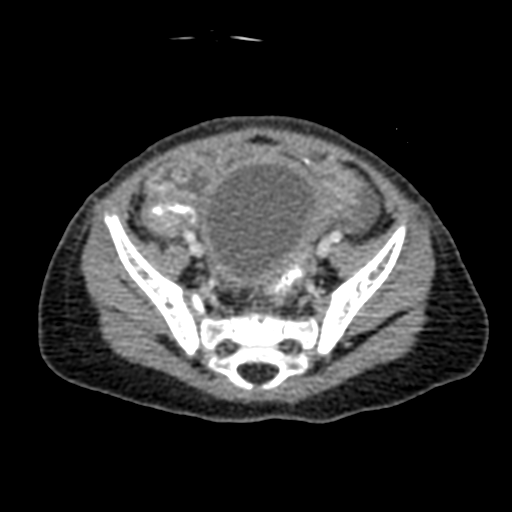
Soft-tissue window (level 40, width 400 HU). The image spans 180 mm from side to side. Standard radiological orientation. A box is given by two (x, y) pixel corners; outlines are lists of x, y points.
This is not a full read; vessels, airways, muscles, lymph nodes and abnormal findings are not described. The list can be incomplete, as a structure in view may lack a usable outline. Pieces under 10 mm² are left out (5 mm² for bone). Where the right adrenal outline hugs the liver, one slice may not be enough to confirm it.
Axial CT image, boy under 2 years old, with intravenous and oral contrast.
Anatomy:
- Small intestine: outline (242, 141) (272, 144) (276, 150) (244, 157) (223, 169) (213, 181) (203, 202) (197, 228) (187, 227) (163, 199) (147, 198) (144, 195) (142, 187) (146, 178) (165, 160) (195, 151) (219, 150); outline (316, 160) (353, 168) (377, 190) (381, 208) (378, 217) (367, 230) (358, 234) (348, 234) (338, 226) (310, 240) (318, 216) (321, 187) (305, 163); about 10.6 cm² on this slice
- Large intestine: (140, 200)-(180, 237); outline (308, 242) (311, 242) (313, 245) (308, 260) (307, 270) (301, 280) (297, 292) (287, 305) (274, 305) (266, 297) (261, 285) (290, 263); about 3.3 cm² on this slice
- Urinary bladder: outline (268, 155) (282, 156) (302, 166) (319, 188) (319, 203) (307, 241) (292, 259) (263, 281) (251, 286) (242, 285) (229, 279) (212, 259) (201, 230) (202, 215) (206, 200) (222, 173) (245, 160); about 14.2 cm² on this slice
- Skeleton: outline (107, 215) (117, 216) (129, 241) (140, 255) (163, 277) (181, 289) (182, 299) (193, 319) (199, 339) (198, 346) (192, 354) (189, 354) (181, 346) (156, 305) (125, 268) (105, 222); outline (253, 315) (258, 316) (257, 320) (260, 323) (266, 317) (270, 317) (286, 322) (309, 322) (312, 319) (317, 325) (315, 343) (310, 348) (305, 348) (298, 339) (292, 337) (285, 337) (274, 345) (277, 351) (292, 360) (304, 355) (307, 366) (273, 387) (264, 386) (279, 373) (280, 369) (276, 364) (262, 360) (239, 363) (235, 371) (251, 385) (248, 389) (237, 385) (209, 365) (213, 357) (219, 361) (226, 359) (243, 346) (231, 338) (224, 337) (209, 349) (201, 340) (201, 324) (204, 319) (219, 321) (250, 318); outline (402, 226) (404, 228) (403, 241) (387, 277) (359, 308) (329, 351) (320, 353) (317, 349) (318, 343) (332, 294) (365, 266)
- Outer skin contour: outline (238, 114) (290, 115) (333, 128) (378, 155) (423, 195) (453, 239) (486, 313) (486, 346) (471, 371) (402, 403) (331, 421) (221, 422) (170, 413) (93, 391) (66, 380) (50, 367) (38, 342) (38, 303) (52, 255) (74, 214) (115, 170) (148, 145) (191, 124)